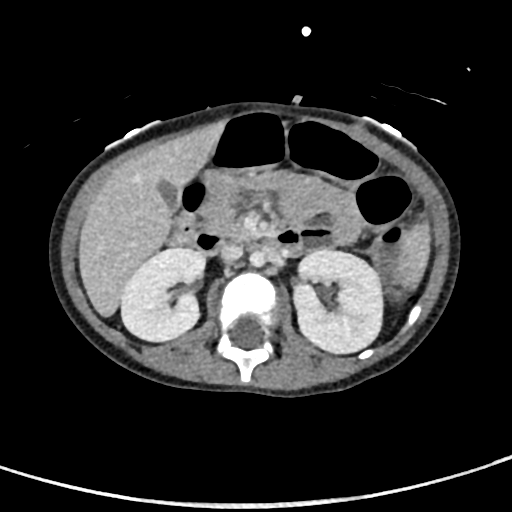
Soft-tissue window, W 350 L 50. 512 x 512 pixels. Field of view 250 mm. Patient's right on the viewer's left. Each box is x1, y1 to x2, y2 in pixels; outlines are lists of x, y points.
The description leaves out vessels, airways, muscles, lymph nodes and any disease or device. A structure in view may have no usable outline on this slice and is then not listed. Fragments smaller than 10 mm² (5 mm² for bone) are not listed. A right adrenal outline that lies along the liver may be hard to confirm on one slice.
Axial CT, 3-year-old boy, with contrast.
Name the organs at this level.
Liver, right kidney, gallbladder, large bowel, duodenum, small bowel, pancreas, vertebral canal, left kidney and spleen.
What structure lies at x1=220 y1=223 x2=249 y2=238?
Pancreas.
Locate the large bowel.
Outline [194, 180, 202, 180, 206, 187, 205, 198, 196, 212, 196, 231, 193, 236, 194, 246, 167, 246, 164, 242, 170, 231, 172, 221, 171, 214, 178, 208, 180, 203, 180, 189]; outline [253, 111, 275, 112, 288, 126, 312, 119, 344, 130, 379, 157, 381, 163, 377, 172, 380, 175, 405, 177, 414, 199, 401, 218, 409, 228, 397, 259, 397, 277, 408, 292, 404, 302, 394, 305, 384, 291, 370, 253, 376, 233, 360, 213, 350, 189, 298, 169, 287, 161, 256, 173, 231, 172, 209, 165, 207, 158, 227, 120, 236, 114]; x1=316 y1=211 x2=328 y2=216; area 35.0 cm².
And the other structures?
- Liver: outline [218, 123, 223, 126, 217, 138, 185, 184, 178, 185, 162, 175, 154, 179, 155, 193, 170, 215, 169, 229, 160, 245, 127, 279, 116, 309, 109, 316, 103, 315, 86, 292, 79, 261, 84, 220, 97, 194, 112, 174, 128, 161]; area 27.2 cm²
- Right kidney: outline [170, 248, 190, 248, 205, 256, 205, 267, 197, 280, 191, 283, 178, 281, 167, 289, 170, 309, 176, 305, 179, 295, 190, 292, 197, 303, 199, 315, 196, 322, 178, 336, 165, 341, 148, 341, 137, 337, 124, 325, 121, 314, 122, 293, 129, 279, 143, 263]; area 13.5 cm²
- Gallbladder: x1=155 y1=177 x2=180 y2=210; area 1.4 cm²
- Duodenum: outline [201, 231, 208, 231, 237, 240, 245, 240, 250, 237, 276, 234, 278, 236, 279, 242, 274, 246, 261, 247, 250, 250, 245, 249, 238, 244, 229, 243, 225, 245, 217, 254, 213, 256, 208, 256, 202, 250, 197, 248, 194, 244, 196, 235]; area 2.7 cm²
- Small bowel: outline [282, 167, 337, 186, 353, 199, 366, 225, 354, 244, 285, 257, 279, 250, 279, 233, 289, 224, 265, 200, 251, 208, 240, 223, 226, 222, 217, 232, 198, 227, 198, 210, 208, 195, 203, 169, 256, 176]; area 21.8 cm²
- Vertebral canal: x1=231 y1=316 x2=264 y2=348
- Left kidney: outline [324, 250, 356, 256, 367, 263, 379, 279, 381, 327, 368, 345, 351, 353, 326, 351, 304, 336, 298, 324, 293, 299, 297, 282, 310, 284, 328, 312, 334, 312, 339, 306, 340, 285, 337, 282, 302, 279, 297, 274, 304, 257]; area 16.6 cm²
- Spleen: x1=398 y1=221 x2=429 y2=290; area 3.8 cm²
- Bone: outline [224, 336, 227, 337, 230, 344, 233, 347, 244, 351, 256, 350, 266, 344, 270, 346, 270, 351, 266, 359, 254, 366, 249, 378, 246, 381, 242, 379, 238, 365, 233, 360, 224, 356, 218, 348, 220, 341]; x1=221 y1=274 x2=274 y2=327; x1=361 y1=351 x2=371 y2=357; x1=410 y1=308 x2=419 y2=321
- Body surface (skin): outline [243, 102, 355, 114, 380, 126, 409, 150, 424, 156, 445, 183, 459, 221, 459, 266, 455, 283, 443, 312, 427, 336, 400, 363, 384, 373, 340, 391, 303, 397, 173, 387, 133, 373, 107, 357, 66, 314, 50, 274, 48, 242, 56, 209, 76, 175, 98, 154, 114, 149, 169, 118, 212, 106]